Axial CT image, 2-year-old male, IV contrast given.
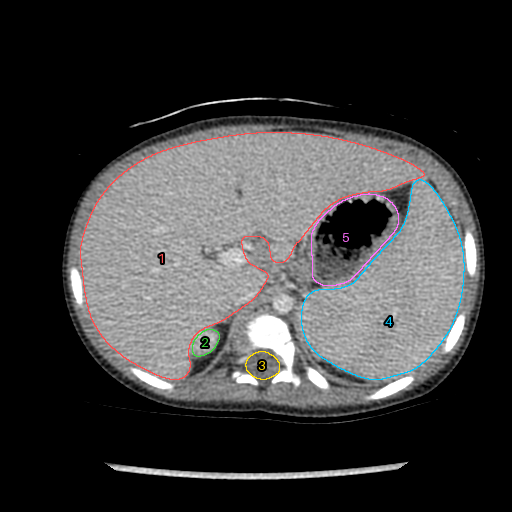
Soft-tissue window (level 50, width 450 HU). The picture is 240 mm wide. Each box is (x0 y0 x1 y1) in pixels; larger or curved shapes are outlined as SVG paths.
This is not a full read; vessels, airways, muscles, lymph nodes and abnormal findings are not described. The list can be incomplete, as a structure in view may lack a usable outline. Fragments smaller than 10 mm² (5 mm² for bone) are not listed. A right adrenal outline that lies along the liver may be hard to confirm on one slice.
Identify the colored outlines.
1: liver
2: right kidney
3: spinal canal
4: spleen
5: stomach
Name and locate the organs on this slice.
Spinal canal: (245 351 279 379)
Liver: outline M256 132L305 133L355 142L401 158L419 168L424 175L390 189L357 193L334 202L321 213L283 262L271 259L268 243L262 237L245 236L241 241L245 257L267 273L265 283L251 301L193 337L188 349L190 367L184 377H161L129 361L112 348L90 317L80 259L86 224L107 187L144 158L195 141Z
Spleen: outline M418 179L428 183L437 193L459 234L464 262L459 306L447 334L419 366L382 379L360 377L322 358L310 347L301 325L302 305L312 291L340 288L359 276L400 230L407 214L412 184Z
Stomach: outline M368 193L383 196L392 202L398 213L396 229L350 280L336 285L316 282L312 277L311 255V233L314 226L337 203Z
Right kidney: (192 329 219 356)
Skeleton: (71 269 82 303); (132 368 171 389); (234 372 257 384); outline M262 315H269L278 318L286 325L290 336L289 340L294 346L293 360L289 366L284 362L283 358L271 348L258 347L253 344L248 334L250 330L248 326L256 318Z; (272 370 299 385); (308 369 327 388); (371 377 412 398); (445 315 464 351); (464 232 476 274)
Outer skin contour: outline M232 114L330 118L386 128L426 145L457 173L471 198L481 230L483 291L467 347L454 368L435 388L404 403L340 417L199 411L164 405L136 393L111 376L87 350L70 317L62 280L66 232L82 192L106 164L142 140L181 124Z